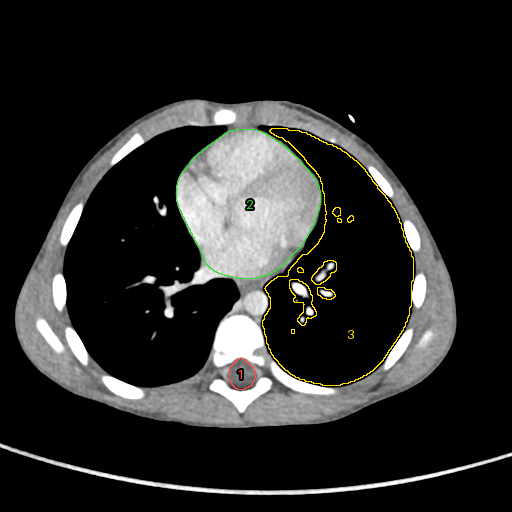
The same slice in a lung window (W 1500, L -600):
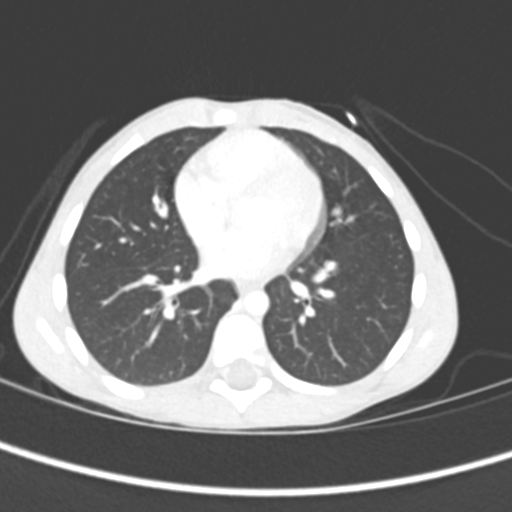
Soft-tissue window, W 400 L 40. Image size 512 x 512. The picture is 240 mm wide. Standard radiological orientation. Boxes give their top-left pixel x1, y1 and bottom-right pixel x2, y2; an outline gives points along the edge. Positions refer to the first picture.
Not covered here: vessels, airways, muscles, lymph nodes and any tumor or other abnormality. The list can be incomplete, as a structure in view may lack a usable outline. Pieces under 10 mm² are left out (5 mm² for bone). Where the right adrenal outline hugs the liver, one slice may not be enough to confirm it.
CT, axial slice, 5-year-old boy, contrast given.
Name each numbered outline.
1: spinal canal
2: heart
3: left lung
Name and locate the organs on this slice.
- Right lung: outline [188, 127, 222, 128, 218, 135, 188, 158, 173, 184, 173, 201, 197, 251, 197, 266, 185, 281, 175, 277, 170, 283, 160, 283, 156, 275, 147, 273, 120, 290, 144, 284, 154, 287, 161, 293, 161, 314, 166, 320, 172, 320, 176, 314, 178, 304, 172, 301, 176, 295, 193, 286, 203, 287, 213, 280, 227, 280, 235, 288, 237, 298, 218, 320, 207, 356, 195, 372, 167, 383, 131, 383, 103, 367, 77, 331, 68, 308, 64, 273, 66, 253, 84, 209, 104, 177, 129, 154, 157, 136] with a hole [155, 193, 168, 206, 165, 218, 153, 208, 151, 197]; about 57.6 cm² on this slice
- Heart: outline [235, 129, 258, 130, 281, 143, 309, 170, 320, 190, 317, 215, 301, 246, 275, 271, 247, 279, 218, 273, 205, 263, 176, 201, 176, 185, 182, 171, 204, 148]; about 35.1 cm² on this slice
- Spinal canal: outline [239, 358, 242, 358, 247, 361, 255, 371, 255, 377, 252, 384, 244, 389, 235, 388, 228, 378, 228, 371, 230, 366]
- Esophagus: x1=241 y1=280 x2=256 y2=293
- Left lung: outline [271, 128, 306, 132, 340, 148, 356, 160, 394, 208, 413, 257, 411, 306, 403, 330, 372, 371, 348, 383, 322, 385, 299, 379, 278, 363, 266, 343, 262, 320, 270, 307, 270, 298, 264, 288, 277, 276, 286, 276, 297, 259, 318, 242, 326, 220, 320, 178, 287, 141, 269, 131] with a hole [328, 260, 336, 263, 336, 269, 316, 284, 311, 278] with a hole [291, 279, 304, 283, 312, 296, 311, 304, 316, 314, 307, 317, 303, 325, 297, 319, 304, 304, 293, 300, 295, 295, 289, 287] with a hole [318, 287, 330, 289, 335, 295, 330, 299, 323, 298, 317, 293]; about 50.5 cm² on this slice
- Skeleton: x1=37 y1=319 x2=63 y2=352; x1=52 y1=274 x2=65 y2=309; x1=60 y1=204 x2=81 y2=244; x1=66 y1=328 x2=87 y2=364; outline [104, 376, 115, 378, 117, 380, 133, 386, 139, 389, 143, 394, 141, 397, 136, 399, 125, 398, 118, 395, 114, 393, 104, 383]; outline [136, 134, 138, 134, 141, 137, 143, 140, 142, 143, 132, 149, 116, 162, 112, 163, 112, 159, 114, 156]; outline [261, 378, 267, 378, 271, 382, 269, 388, 249, 403, 243, 411, 239, 411, 235, 405, 225, 396, 210, 388, 210, 386, 215, 380, 221, 380, 232, 390, 245, 391, 254, 388]; x1=214 y1=110 x2=235 y2=123; outline [230, 317, 243, 322, 254, 323, 259, 328, 262, 337, 262, 345, 255, 348, 252, 351, 252, 354, 254, 356, 260, 356, 263, 359, 261, 365, 252, 362, 245, 357, 237, 357, 220, 366, 214, 362, 214, 354, 216, 351, 214, 343, 218, 329, 222, 322]; outline [273, 362, 281, 371, 295, 380, 314, 386, 331, 389, 333, 390, 333, 392, 326, 394, 317, 394, 301, 392, 293, 389, 276, 377, 271, 367, 271, 364]; x1=369 y1=167 x2=392 y2=196; x1=384 y1=329 x2=412 y2=369; x1=404 y1=221 x2=420 y2=250; x1=412 y1=274 x2=426 y2=307
- Outer skin contour: outline [183, 100, 275, 100, 299, 104, 346, 128, 374, 151, 397, 178, 421, 215, 451, 280, 455, 299, 455, 332, 447, 353, 431, 373, 399, 393, 333, 421, 226, 431, 149, 419, 86, 399, 52, 381, 31, 362, 16, 332, 16, 303, 24, 280, 74, 181, 96, 153, 133, 122, 163, 106]